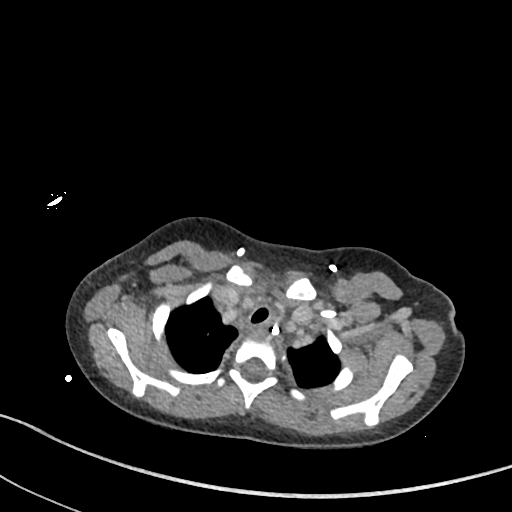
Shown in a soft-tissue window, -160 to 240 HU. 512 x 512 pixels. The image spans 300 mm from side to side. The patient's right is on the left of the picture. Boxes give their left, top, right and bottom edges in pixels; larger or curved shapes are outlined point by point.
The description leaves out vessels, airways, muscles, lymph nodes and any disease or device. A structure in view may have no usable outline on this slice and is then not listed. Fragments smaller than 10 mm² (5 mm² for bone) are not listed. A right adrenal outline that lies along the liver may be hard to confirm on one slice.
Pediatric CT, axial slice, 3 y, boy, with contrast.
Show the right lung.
Outline (203, 298) (211, 301) (221, 324) (231, 327) (236, 335) (223, 350) (214, 369) (195, 373) (181, 365) (174, 356) (166, 335) (166, 325) (175, 310) (191, 306).
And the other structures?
- Spinal canal: left=242, top=357, right=266, bottom=383
- Left lung: left=288, top=338, right=339, bottom=387
- Esophagus: left=257, top=316, right=286, bottom=338
- Bones: outline (112, 328) (122, 333) (125, 339) (127, 353) (132, 364) (139, 371) (147, 376) (175, 387) (178, 390) (177, 393) (172, 394) (165, 389) (152, 384) (147, 384) (141, 395) (135, 394) (133, 391) (134, 382) (132, 376) (108, 336) (108, 331); left=152, top=306, right=169, bottom=337; left=172, top=371, right=217, bottom=383; left=187, top=285, right=209, bottom=302; left=218, top=379, right=223, bottom=385; left=227, top=266, right=250, bottom=285; outline (232, 370) (237, 371) (244, 380) (251, 384) (260, 383) (267, 378) (273, 378) (275, 382) (269, 387) (259, 392) (247, 405) (244, 399) (243, 392) (230, 374); outline (248, 341) (258, 344) (265, 344) (271, 349) (275, 358) (275, 365) (273, 368) (268, 367) (263, 360) (257, 356) (252, 356) (243, 361) (238, 361) (236, 359) (236, 355) (239, 349) (245, 342); left=287, top=278, right=315, bottom=299; left=293, top=391, right=301, bottom=398; left=328, top=332, right=341, bottom=352; outline (397, 356) (404, 357) (410, 363) (411, 370) (399, 382) (395, 390) (384, 401) (379, 409) (377, 421) (374, 424) (369, 425) (366, 423) (365, 414) (361, 411) (350, 413) (338, 418) (334, 418) (332, 416) (331, 413) (333, 410) (363, 402) (374, 396) (382, 387) (390, 366); left=335, top=368, right=351, bottom=389
- Skin surface: outline (186, 217) (213, 218) (259, 241) (312, 249) (356, 246) (391, 257) (439, 289) (453, 306) (464, 342) (463, 363) (454, 384) (426, 416) (403, 433) (376, 445) (347, 449) (292, 449) (246, 439) (192, 435) (127, 414) (99, 393) (79, 370) (66, 335) (68, 304) (79, 283) (96, 267) (163, 225)